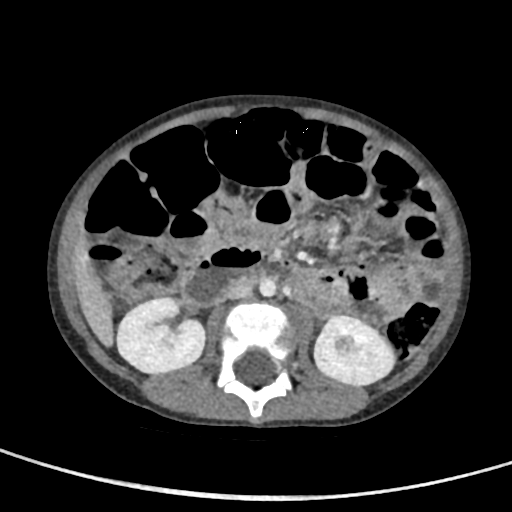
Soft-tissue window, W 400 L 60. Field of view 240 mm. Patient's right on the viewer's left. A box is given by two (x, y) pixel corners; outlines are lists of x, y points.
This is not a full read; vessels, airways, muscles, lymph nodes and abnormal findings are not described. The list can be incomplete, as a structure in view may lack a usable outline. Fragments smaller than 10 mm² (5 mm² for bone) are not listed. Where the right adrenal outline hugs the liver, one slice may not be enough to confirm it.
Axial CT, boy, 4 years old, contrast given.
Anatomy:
Liver: outline (80, 231) (85, 241) (87, 260) (91, 273) (109, 306) (112, 328) (112, 340) (109, 346) (105, 345) (90, 327) (80, 300) (75, 274) (75, 246). The large intestine is at outline (261, 105) (285, 106) (363, 133) (367, 144) (361, 161) (353, 163) (322, 151) (299, 161) (293, 167) (289, 184) (268, 188) (236, 183) (218, 170) (220, 184) (216, 191) (238, 195) (246, 207) (243, 218) (233, 225) (222, 226) (215, 223) (199, 205) (171, 217) (161, 235) (171, 241) (185, 267) (178, 288) (170, 294) (141, 299) (123, 312) (114, 313) (93, 273) (82, 228) (84, 215) (89, 212) (88, 200) (98, 183) (120, 158) (161, 132) (189, 123) (201, 129) (204, 139) (213, 121); outline (417, 300) (423, 300) (441, 307) (441, 314) (434, 328) (417, 351) (408, 359) (398, 361) (394, 350) (386, 338) (383, 327) (387, 321) (399, 315). Right kidney: outline (159, 298) (177, 298) (183, 302) (177, 314) (166, 317) (162, 324) (166, 324) (175, 334) (183, 321) (194, 319) (205, 331) (205, 342) (200, 355) (190, 364) (172, 371) (149, 373) (138, 369) (122, 356) (116, 335) (121, 320) (128, 312) (145, 302). The small intestine is at outline (373, 140) (401, 154) (418, 172) (438, 205) (438, 222) (448, 252) (445, 293) (439, 303) (414, 299) (399, 313) (380, 323) (348, 313) (323, 318) (316, 316) (293, 294) (293, 287) (303, 268) (320, 268) (326, 255) (342, 246) (350, 232) (350, 225) (345, 219) (337, 223) (324, 245) (309, 246) (288, 234) (270, 246) (224, 243) (195, 257) (184, 255) (169, 234) (172, 219) (188, 212) (200, 212) (218, 231) (227, 230) (249, 215) (260, 194) (288, 187) (294, 181) (298, 164) (324, 153) (357, 165) (363, 161). Duodenum: outline (225, 245) (257, 248) (273, 257) (292, 262) (299, 269) (297, 277) (293, 282) (286, 284) (277, 284) (270, 279) (257, 284) (236, 282) (230, 286) (225, 296) (213, 305) (200, 307) (189, 303) (180, 291) (183, 280) (205, 255). The left kidney is at outline (340, 315) (365, 323) (391, 349) (394, 357) (393, 366) (380, 379) (368, 384) (347, 383) (327, 376) (316, 364) (314, 347) (318, 336) (329, 319). The skeleton is at outline (254, 303) (278, 308) (285, 316) (286, 323) (274, 343) (284, 349) (286, 354) (279, 359) (265, 347) (249, 345) (232, 362) (234, 378) (254, 392) (273, 383) (282, 372) (285, 372) (290, 384) (285, 395) (270, 398) (263, 405) (261, 414) (256, 417) (250, 413) (243, 399) (234, 393) (224, 391) (224, 387) (218, 385) (224, 356) (223, 342) (228, 337) (234, 340) (237, 338) (226, 325) (227, 318) (235, 307). Outer skin contour at outline (227, 95) (313, 98) (378, 120) (402, 135) (431, 162) (461, 209) (471, 249) (471, 285) (458, 333) (439, 364) (412, 392) (370, 419) (341, 427) (275, 429) (210, 427) (174, 421) (126, 401) (100, 383) (74, 355) (56, 325) (48, 296) (47, 251) (56, 214) (73, 184) (110, 145) (141, 124) (183, 104).